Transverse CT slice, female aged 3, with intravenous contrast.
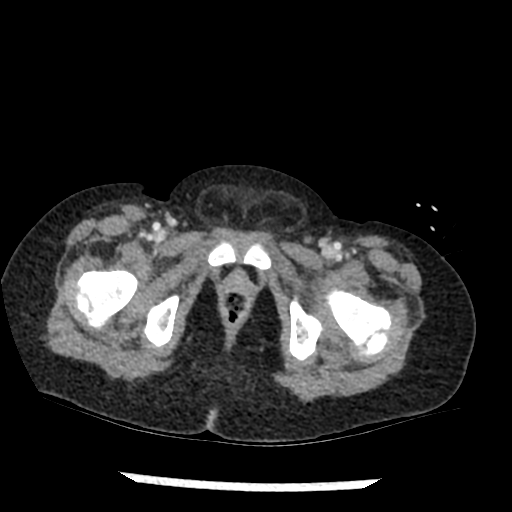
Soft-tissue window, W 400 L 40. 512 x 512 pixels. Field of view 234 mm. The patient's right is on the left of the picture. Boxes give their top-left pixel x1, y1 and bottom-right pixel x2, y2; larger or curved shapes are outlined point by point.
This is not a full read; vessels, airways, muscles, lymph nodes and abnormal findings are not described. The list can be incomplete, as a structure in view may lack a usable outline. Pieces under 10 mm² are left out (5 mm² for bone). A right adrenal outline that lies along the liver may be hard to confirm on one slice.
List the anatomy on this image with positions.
| Structure | Location |
|---|---|
| Rectum | x1=220 y1=287 x2=251 y2=330; area 2.1 cm² |
| Upper right femur | outline [118, 270, 126, 271, 133, 275, 137, 280, 137, 286, 130, 299, 114, 312, 103, 325, 90, 326, 80, 313, 76, 302, 78, 281, 83, 274, 89, 271, 107, 272]; area 5.3 cm² |
| Upper left femur | outline [334, 287, 369, 304, 379, 306, 389, 313, 391, 323, 385, 330, 387, 341, 380, 351, 372, 355, 363, 353, 338, 323, 325, 297, 326, 292]; area 5.4 cm² |
| Remaining bones | x1=144 y1=296 x2=178 y2=346; x1=208 y1=243 x2=235 y2=266; x1=244 y1=245 x2=270 y2=269; x1=289 y1=301 x2=321 y2=359 |
| Body surface (skin) | outline [234, 164, 261, 166, 287, 174, 308, 186, 338, 214, 403, 229, 427, 242, 446, 259, 467, 290, 475, 320, 467, 368, 447, 401, 419, 417, 367, 425, 301, 444, 260, 446, 231, 443, 210, 435, 176, 437, 151, 433, 86, 413, 39, 387, 20, 353, 1, 302, 1, 270, 29, 230, 58, 203, 88, 188, 130, 183, 154, 194, 162, 194, 199, 170] |